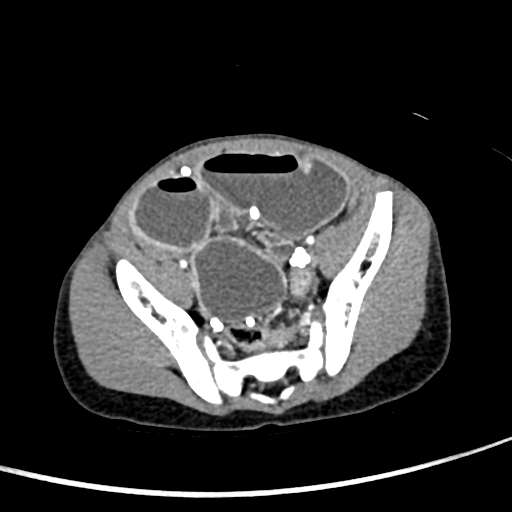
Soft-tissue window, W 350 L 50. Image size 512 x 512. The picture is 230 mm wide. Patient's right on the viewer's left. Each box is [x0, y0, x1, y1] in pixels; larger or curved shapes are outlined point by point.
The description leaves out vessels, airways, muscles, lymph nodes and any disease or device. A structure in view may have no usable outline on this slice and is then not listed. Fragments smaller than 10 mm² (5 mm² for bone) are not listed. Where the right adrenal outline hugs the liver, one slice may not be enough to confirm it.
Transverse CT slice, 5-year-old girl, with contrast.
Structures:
| Organ or tissue | Where |
|---|---|
| Small intestine | outline 225,151 290,152 299,157 314,154 340,169 348,180 343,207 301,237 285,260 284,299 264,313 234,323 213,319 203,311 190,265 190,252 154,259 141,248 130,224 132,204 148,184 163,177 189,174 200,161 |
| Rectum | [225, 325, 268, 349] |
| Large intestine | [289, 267, 311, 297]; [348, 182, 357, 209] |
| Bones | outline 122,259 190,317 197,328 195,343 207,362 214,383 215,362 206,352 206,337 222,361 239,362 264,353 306,349 311,324 317,322 322,332 318,348 322,357 321,367 307,381 302,379 296,365 290,365 280,377 268,381 246,374 241,378 237,395 230,395 219,388 219,403 204,399 190,386 167,346 124,300 116,276 116,266; [252, 394, 273, 402]; outline 384,191 392,194 388,248 362,298 347,357 340,369 331,375 325,367 327,330 323,305 332,282 351,259 364,235 376,195 |
| Skin surface | outline 246,134 281,135 332,148 395,178 422,201 437,229 449,295 451,335 443,364 425,384 398,400 354,415 295,425 245,431 188,431 119,421 89,411 66,388 54,354 54,317 66,272 124,192 153,165 193,142 |